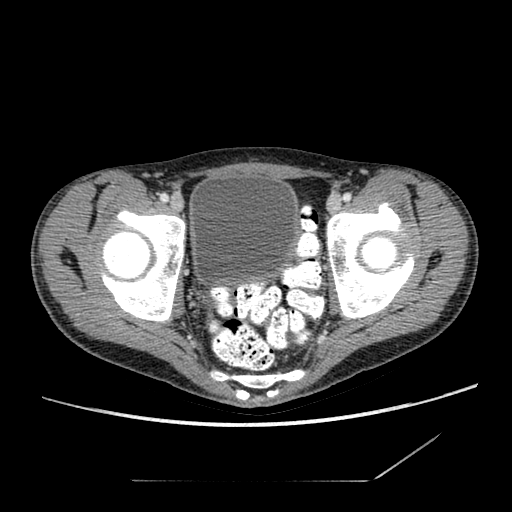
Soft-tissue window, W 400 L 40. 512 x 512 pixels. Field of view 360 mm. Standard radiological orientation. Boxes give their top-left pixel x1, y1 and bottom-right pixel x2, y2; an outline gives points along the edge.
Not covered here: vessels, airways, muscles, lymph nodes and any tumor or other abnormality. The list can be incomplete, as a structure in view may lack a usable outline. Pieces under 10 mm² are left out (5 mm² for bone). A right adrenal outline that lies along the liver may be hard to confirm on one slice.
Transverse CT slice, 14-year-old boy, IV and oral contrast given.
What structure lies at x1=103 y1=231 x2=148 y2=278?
Right proximal femur.
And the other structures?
Large intestine: outline [304, 203, 313, 205, 320, 218, 317, 235, 322, 249, 325, 308, 321, 318, 311, 322, 306, 341, 295, 347, 275, 349, 264, 339, 262, 327, 235, 315, 216, 313, 210, 306, 208, 294, 213, 286, 279, 280, 295, 257, 299, 209]
Urinary bladder: outline [225, 175, 266, 176, 288, 184, 293, 190, 298, 205, 295, 244, 290, 262, 276, 275, 223, 284, 204, 285, 198, 281, 190, 233, 190, 196, 200, 182]
Rectum: x1=209 y1=318 x2=274 y2=370
Left proximal femur: x1=361 y1=238 x2=397 y2=269
Other bones: outline [124, 210, 137, 215, 175, 216, 184, 223, 183, 254, 167, 319, 143, 319, 125, 311, 102, 279, 104, 274, 115, 281, 137, 281, 146, 276, 157, 260, 149, 238, 126, 226, 118, 218, 118, 214]; x1=212 y1=372 x2=228 y2=380; outline [294, 370, 302, 371, 303, 375, 299, 379, 292, 381, 286, 379, 279, 379, 265, 387, 253, 387, 245, 385, 232, 377, 235, 375, 263, 376, 286, 374] with a hole [256, 380, 262, 381, 265, 385, 255, 386, 250, 383, 251, 381]; x1=236 y1=390 x2=249 y2=399; x1=267 y1=390 x2=277 y2=396; outline [384, 203, 399, 218, 398, 231, 376, 230, 365, 234, 356, 247, 354, 259, 367, 272, 380, 274, 400, 267, 410, 257, 407, 254, 410, 254, 413, 268, 406, 281, 382, 309, 362, 317, 348, 317, 341, 309, 336, 285, 325, 267, 328, 262, 328, 222, 340, 213, 377, 213, 379, 206]
Skin surface: outline [241, 146, 293, 148, 356, 162, 404, 166, 446, 184, 467, 209, 478, 243, 475, 278, 462, 309, 451, 324, 425, 345, 381, 367, 315, 395, 260, 411, 244, 411, 207, 401, 128, 371, 88, 353, 61, 332, 38, 296, 30, 259, 37, 221, 55, 193, 71, 181, 105, 168, 161, 162, 196, 152]